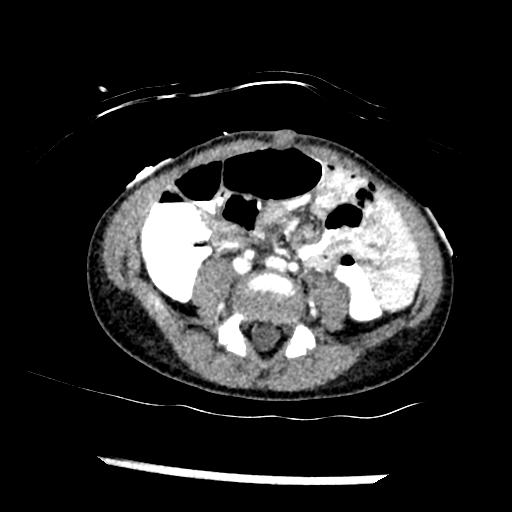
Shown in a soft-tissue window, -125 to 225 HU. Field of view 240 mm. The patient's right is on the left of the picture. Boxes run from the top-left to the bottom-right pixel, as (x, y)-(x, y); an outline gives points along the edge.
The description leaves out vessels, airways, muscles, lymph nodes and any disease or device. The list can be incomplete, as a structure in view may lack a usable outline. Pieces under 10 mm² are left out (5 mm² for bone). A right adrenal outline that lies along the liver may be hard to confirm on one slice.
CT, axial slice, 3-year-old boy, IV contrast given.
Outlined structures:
| Structure | Location |
|---|---|
| Small bowel | outline (326, 159) (378, 184) (409, 224) (421, 254) (422, 270) (417, 290) (403, 309) (387, 311) (382, 308) (361, 263) (347, 251) (338, 256) (331, 270) (323, 272) (309, 270) (282, 239) (269, 241) (261, 247) (243, 247) (230, 254) (215, 253) (212, 222) (216, 217) (252, 235) (264, 203) (301, 197) (323, 182) |
| Large bowel | outline (287, 146) (296, 146) (322, 163) (324, 171) (320, 182) (296, 197) (262, 201) (251, 233) (223, 220) (220, 217) (221, 206) (210, 223) (212, 251) (197, 270) (190, 299) (177, 301) (160, 290) (143, 263) (140, 235) (148, 210) (164, 186) (203, 160) (219, 158) (223, 161) (226, 156) (255, 148); outline (346, 253) (354, 257) (361, 266) (375, 300) (382, 311) (382, 315) (377, 319) (360, 322) (352, 319) (348, 315) (350, 306) (350, 294) (348, 288) (334, 276) (334, 270) (338, 264) (339, 258) |
| Bone | (218, 313)-(246, 356); (249, 274)-(293, 295); (285, 325)-(315, 357) |
| Body surface (skin) | outline (242, 131) (290, 131) (340, 144) (396, 181) (434, 216) (451, 250) (452, 298) (437, 341) (410, 370) (381, 386) (351, 395) (303, 401) (257, 401) (211, 393) (167, 377) (129, 355) (103, 329) (94, 313) (87, 283) (88, 249) (102, 215) (146, 168) (215, 137) |